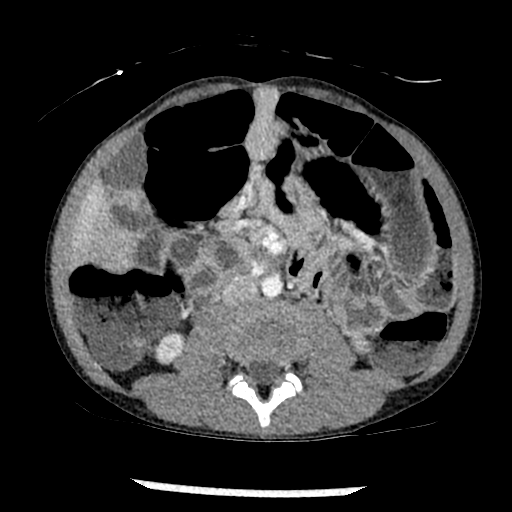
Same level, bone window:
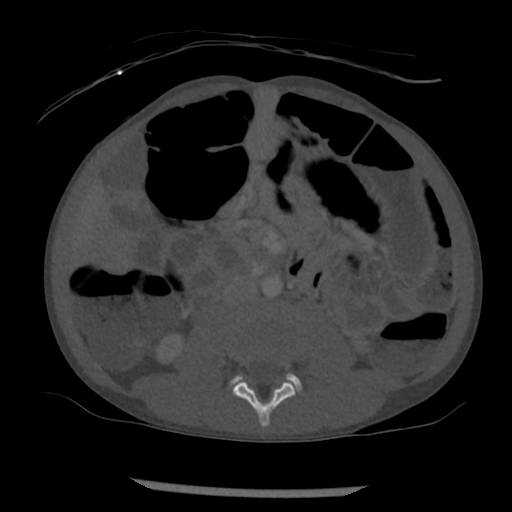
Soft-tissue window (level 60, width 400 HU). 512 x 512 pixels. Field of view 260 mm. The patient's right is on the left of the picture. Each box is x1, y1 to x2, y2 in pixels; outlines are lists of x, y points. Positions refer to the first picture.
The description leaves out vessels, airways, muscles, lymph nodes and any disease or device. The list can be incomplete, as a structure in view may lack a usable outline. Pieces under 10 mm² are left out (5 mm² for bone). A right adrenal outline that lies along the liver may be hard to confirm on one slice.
Axial CT, 8 y, male, with intravenous contrast.
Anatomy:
- Liver: outline [97, 179, 101, 182, 103, 186, 103, 194, 99, 208, 89, 231, 81, 242, 74, 247, 72, 244, 72, 235, 80, 208, 90, 186]
- Gallbladder: x1=105 y1=133 x2=145 y2=190
- Duodenum: x1=189 y1=291 x2=213 y2=312
- Small intestine: outline [260, 88, 294, 90, 367, 114, 382, 124, 415, 158, 439, 196, 452, 235, 456, 290, 449, 308, 423, 309, 407, 316, 385, 319, 369, 331, 350, 333, 332, 318, 321, 292, 316, 298, 307, 296, 283, 272, 274, 271, 255, 260, 246, 271, 231, 275, 219, 286, 196, 292, 188, 290, 168, 261, 157, 269, 136, 265, 116, 270, 94, 261, 83, 261, 69, 268, 72, 252, 91, 231, 104, 193, 109, 188, 119, 192, 140, 190, 153, 215, 173, 232, 201, 231, 236, 236, 285, 260, 292, 251, 290, 238, 266, 217, 251, 214, 257, 202, 255, 181, 264, 163, 252, 158, 246, 140, 256, 124, 256, 90] with a hole [311, 152, 329, 152, 345, 157, 376, 194, 384, 210, 385, 228, 371, 250, 364, 249, 339, 231, 306, 189, 298, 173, 298, 164, 304, 155] with a hole [345, 250, 356, 250, 364, 256, 373, 288, 373, 293, 367, 298, 356, 299, 346, 289, 341, 262, 341, 253]
- Large intestine: outline [87, 263, 114, 272, 135, 268, 158, 272, 171, 268, 182, 281, 185, 300, 181, 317, 157, 341, 142, 364, 118, 372, 107, 369, 96, 360, 85, 336, 75, 324, 68, 304, 67, 281, 75, 268]; outline [234, 88, 247, 90, 255, 102, 255, 121, 244, 140, 250, 155, 247, 180, 213, 218, 186, 229, 169, 227, 154, 213, 144, 193, 147, 167, 144, 124, 162, 110]; outline [315, 154, 328, 154, 342, 158, 358, 173, 381, 209, 383, 227, 379, 235, 369, 235, 335, 218, 316, 199, 300, 173, 302, 162]; x1=343 y1=252 x2=371 y2=297; outline [425, 311, 443, 312, 448, 319, 445, 337, 429, 363, 417, 373, 408, 376, 391, 375, 377, 370, 369, 358, 375, 333, 388, 321, 407, 318]
- Right kidney: x1=155 y1=332 x2=183 y2=364
- Left kidney: x1=350 y1=334 x2=369 y2=354
- Bones: outline [288, 373, 291, 373, 298, 378, 301, 384, 301, 389, 294, 395, 280, 402, 270, 412, 269, 423, 265, 426, 262, 426, 260, 424, 258, 414, 252, 406, 245, 399, 236, 396, 232, 392, 233, 385, 230, 385, 230, 381, 237, 375, 240, 375, 242, 377, 240, 380, 244, 381, 254, 391, 256, 397, 262, 403, 266, 403, 271, 399, 274, 389, 278, 388, 283, 382, 287, 380, 286, 375]
- Skin surface: outline [209, 77, 249, 82, 303, 77, 327, 82, 409, 129, 443, 164, 463, 199, 475, 232, 481, 264, 481, 301, 475, 331, 463, 359, 431, 395, 384, 421, 340, 437, 310, 441, 241, 441, 154, 427, 103, 398, 72, 368, 54, 334, 45, 295, 46, 246, 58, 204, 82, 161, 105, 137, 174, 88]